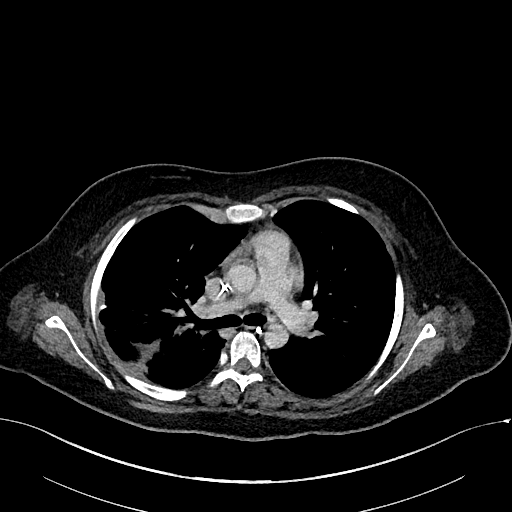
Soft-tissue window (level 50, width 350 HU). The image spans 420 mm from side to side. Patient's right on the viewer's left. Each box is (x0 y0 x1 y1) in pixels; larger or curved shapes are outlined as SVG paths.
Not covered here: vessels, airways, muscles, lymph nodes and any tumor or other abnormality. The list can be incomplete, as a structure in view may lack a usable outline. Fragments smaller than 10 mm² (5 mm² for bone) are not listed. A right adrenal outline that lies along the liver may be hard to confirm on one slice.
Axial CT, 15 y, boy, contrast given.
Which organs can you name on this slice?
Right lung, heart, vertebral canal, esophagus and left lung.
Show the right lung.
Outline M177 206H186L214 224L241 226L246 232L204 275L203 292L195 300L188 296L186 284L183 286L184 297L173 294L185 303L184 306L174 309L164 306L159 310L175 320L171 339L191 330L201 340L212 331L197 329V319L236 316L241 320L237 325L215 329L222 345L215 364L205 375L185 387H168L149 377V364L154 357L166 354L161 349L165 340L156 337L150 341H130L133 353L125 359L110 344L106 335L108 328L101 321L100 313L111 303L102 288V278L118 245L144 219Z.
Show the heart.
Outline M271 228L279 229L289 236L303 265L300 296L303 326L294 332L285 326L269 302L222 304L216 291L215 279L231 257L251 237Z.
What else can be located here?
Vertebral canal: (236 358 250 371)
Esophagus: outline M255 326H263L266 330L260 340L257 339L253 333L247 331L246 329Z
Left lung: outline M300 200L324 202L361 217L381 239L395 274L393 317L377 358L356 381L321 397L303 395L287 387L274 372L269 355L272 350L284 347L291 338L310 340L325 334L314 326L320 315L313 303L318 281L313 284L311 296L306 298L302 254L291 236L274 220L283 208Z
Bone: outline M55 315L63 322L73 342L84 357L92 365L98 368L109 380V387L106 384L104 378L77 352L69 336L61 328L49 327L46 325V320Z; outline M131 220L134 221L133 223L116 245L105 265L97 289L94 304V312L92 316L90 293L92 281L98 264L114 236L123 226Z; outline M127 376L151 386L177 392L182 391L185 394L179 399H158L133 386L127 380Z; outline M229 369H232L243 376L257 373L262 378L261 380L257 379L248 383L243 390L240 388V385L230 377H227L217 383L212 384V382L219 373Z; (221 354 226 363); (227 205 261 221); (231 332 259 366); outline M331 199L341 200L349 204L356 210V212L332 203L330 201Z; outline M398 278L401 282L403 293V308L399 330L387 355L375 371L372 373L382 356L392 329L396 308V284Z; outline M427 323L431 324L435 330V334L431 337L422 339L414 347L409 356V359L406 361L402 368L377 392L376 390L387 381L403 364L420 332Z
Body surface (skin): outline M322 156H341L384 166L404 176L425 195L453 241L485 273L510 310V352L498 365L465 381L432 403L372 429L342 435L309 434L265 441L141 429L101 415L28 375L0 368V267L39 242L68 207L96 181L119 170L144 164H180L209 171L242 173Z